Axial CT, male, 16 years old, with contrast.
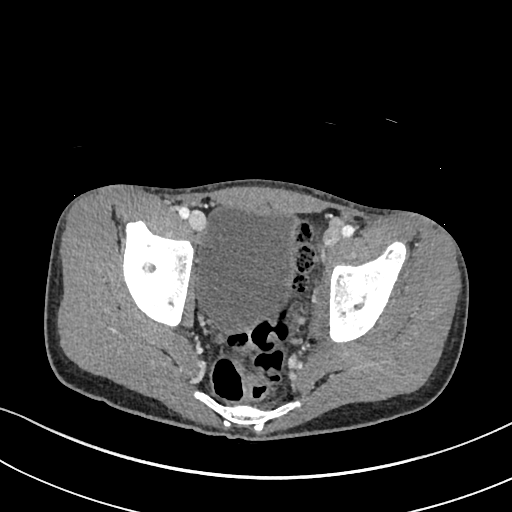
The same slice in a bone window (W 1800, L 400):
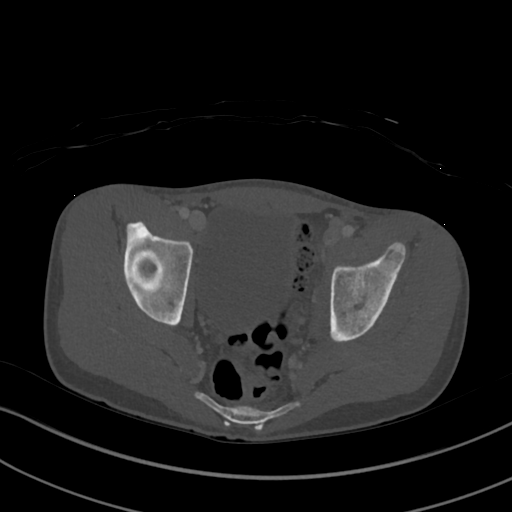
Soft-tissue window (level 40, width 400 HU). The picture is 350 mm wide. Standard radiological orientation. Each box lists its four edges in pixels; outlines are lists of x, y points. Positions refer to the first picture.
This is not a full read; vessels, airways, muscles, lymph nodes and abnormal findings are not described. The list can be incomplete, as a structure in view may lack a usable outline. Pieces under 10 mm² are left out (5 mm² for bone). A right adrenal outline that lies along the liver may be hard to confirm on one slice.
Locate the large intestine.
Outline (303, 218) (318, 223) (315, 272) (305, 304) (287, 341) (281, 382) (273, 390) (246, 366) (239, 354) (222, 349) (220, 336) (224, 330) (246, 330) (261, 320) (270, 320) (286, 308) (293, 280) (295, 230) (298, 220).
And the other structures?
Urinary bladder: outline (221, 205) (296, 215) (291, 277) (285, 305) (275, 315) (245, 328) (227, 328) (215, 323) (199, 310) (196, 301) (200, 240) (208, 214)
Rectum: left=208, top=352, right=269, bottom=404
Skeleton: outline (136, 221) (143, 222) (154, 235) (188, 241) (193, 249) (186, 297) (181, 318) (176, 325) (156, 321) (142, 311) (126, 284) (123, 274) (126, 226) with a hole (146, 260) (156, 266) (146, 276) (139, 269); outline (196, 392) (200, 392) (206, 395) (216, 403) (224, 407) (248, 406) (263, 412) (275, 410) (286, 404) (295, 402) (298, 402) (299, 405) (289, 409) (285, 413) (267, 419) (263, 423) (262, 428) (260, 430) (256, 430) (254, 428) (254, 426) (256, 425) (254, 423) (239, 424) (224, 417) (219, 412) (197, 398) (194, 395); outline (394, 242) (400, 242) (405, 247) (405, 257) (381, 313) (373, 325) (360, 336) (342, 342) (333, 340) (330, 336) (329, 300) (334, 268) (339, 265) (360, 266) (373, 261)
Outer skin contour: outline (252, 179) (290, 182) (364, 206) (414, 212) (429, 218) (452, 237) (467, 272) (467, 321) (455, 369) (445, 387) (430, 403) (412, 413) (356, 431) (255, 443) (202, 435) (124, 413) (71, 389) (56, 376) (46, 352) (44, 300) (54, 233) (66, 207) (86, 192) (114, 184) (191, 188)